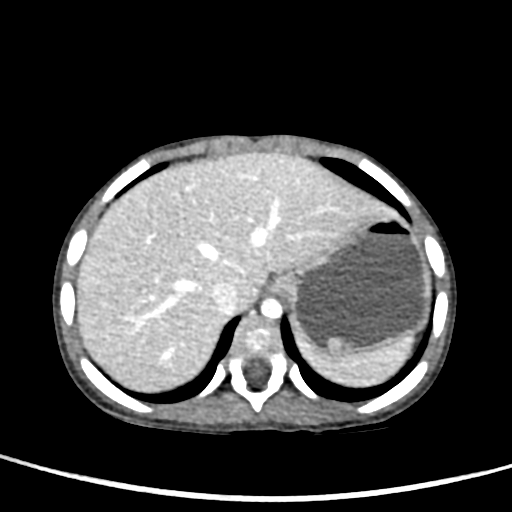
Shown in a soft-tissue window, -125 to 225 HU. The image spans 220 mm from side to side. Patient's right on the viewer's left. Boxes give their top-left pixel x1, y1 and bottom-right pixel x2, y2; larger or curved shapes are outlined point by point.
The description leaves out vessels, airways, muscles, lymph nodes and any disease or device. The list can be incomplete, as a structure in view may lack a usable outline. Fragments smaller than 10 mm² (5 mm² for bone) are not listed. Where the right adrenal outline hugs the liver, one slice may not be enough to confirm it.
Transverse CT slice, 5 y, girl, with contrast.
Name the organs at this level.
Liver, right lung, vertebral canal, stomach, left lung and spleen.
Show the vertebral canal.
Outline [251, 356, 262, 356, 267, 358, 269, 361, 271, 370, 267, 381, 263, 385, 254, 386, 249, 384, 245, 379, 242, 367, 245, 360].
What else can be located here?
- Liver: outline [244, 152, 271, 152, 306, 158, 347, 186, 395, 211, 371, 217, 294, 267, 269, 273, 254, 301, 225, 322, 204, 366, 186, 383, 161, 392, 137, 391, 120, 384, 89, 353, 78, 322, 80, 266, 96, 226, 122, 194, 149, 176, 174, 166]
- Right lung: outline [233, 320, 235, 320, 235, 324, 233, 332, 231, 334, 229, 346, 223, 355, 217, 360, 215, 364, 215, 370, 211, 378, 200, 391, 183, 399, 178, 399, 176, 401, 154, 401, 143, 398, 139, 395, 157, 396, 159, 394, 169, 394, 197, 380, 208, 367, 216, 353, 216, 349, 226, 327]
- Stomach: outline [386, 215, 407, 225, 425, 258, 430, 301, 424, 323, 412, 333, 370, 349, 341, 354, 317, 350, 296, 326, 288, 299, 270, 289, 273, 280, 323, 254, 369, 221]
- Left lung: outline [283, 322, 286, 322, 289, 327, 293, 345, 306, 366, 323, 380, 342, 388, 365, 390, 367, 388, 381, 386, 394, 379, 412, 361, 418, 351, 419, 354, 408, 371, 395, 384, 382, 393, 366, 399, 357, 399, 354, 401, 335, 399, 333, 397, 327, 397, 317, 393, 304, 380, 300, 372, 298, 362, 292, 358, 286, 350, 284, 340, 282, 338]; outline [328, 158, 342, 160, 354, 166, 370, 178, 372, 178, 397, 201, 403, 213, 400, 212, 396, 206, 385, 201, 367, 189, 353, 183, 339, 173, 327, 167, 323, 163, 323, 160]
- Spleen: outline [296, 330, 310, 347, 329, 356, 366, 352, 411, 335, 414, 338, 408, 356, 387, 379, 374, 385, 349, 386, 324, 377, 308, 363, 296, 343, 294, 334]
- Bone: x1=60 y1=284 x2=74 y2=322; x1=68 y1=231 x2=85 y2=263; outline [84, 360, 89, 362, 111, 384, 123, 393, 144, 405, 147, 408, 147, 410, 137, 411, 119, 403, 105, 394, 90, 380, 85, 373, 82, 367, 82, 362]; outline [142, 161, 147, 163, 147, 168, 119, 189, 110, 198, 104, 199, 104, 195, 108, 188, 121, 175]; x1=204 y1=366 x2=224 y2=393; outline [276, 354, 279, 354, 284, 358, 286, 370, 283, 374, 281, 383, 278, 388, 266, 398, 259, 409, 255, 409, 250, 402, 234, 388, 232, 384, 230, 363, 234, 359, 238, 359, 240, 361, 241, 373, 245, 381, 246, 388, 250, 392, 257, 393, 263, 391, 267, 387, 272, 372, 271, 359]; x1=249 y1=337 x2=259 y2=347; x1=289 y1=366 x2=313 y2=396; outline [362, 161, 367, 161, 371, 163, 385, 173, 403, 191, 407, 197, 408, 202, 402, 202, 374, 177, 367, 173, 360, 166, 360, 163]; outline [421, 363, 424, 363, 426, 365, 426, 370, 420, 380, 408, 392, 395, 401, 374, 411, 363, 411, 361, 409, 368, 403, 380, 397, 396, 386]; x1=426 y1=238 x2=443 y2=274; x1=434 y1=293 x2=447 y2=334
- Body surface (skin): outline [222, 134, 298, 135, 358, 152, 394, 176, 436, 224, 449, 251, 455, 275, 453, 330, 436, 377, 425, 392, 401, 412, 377, 423, 332, 433, 193, 433, 143, 426, 112, 417, 94, 405, 72, 379, 56, 338, 52, 292, 60, 249, 73, 221, 105, 183, 137, 158, 181, 140]